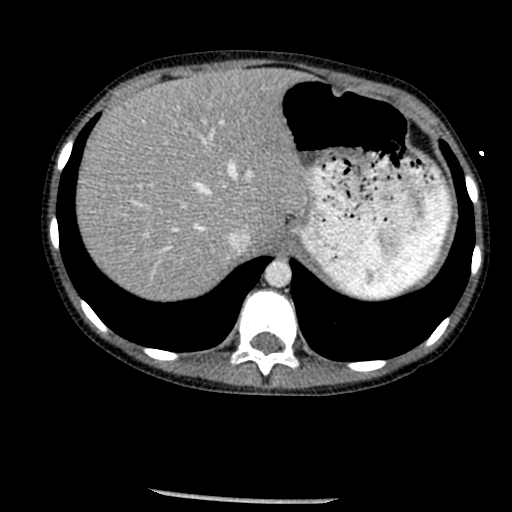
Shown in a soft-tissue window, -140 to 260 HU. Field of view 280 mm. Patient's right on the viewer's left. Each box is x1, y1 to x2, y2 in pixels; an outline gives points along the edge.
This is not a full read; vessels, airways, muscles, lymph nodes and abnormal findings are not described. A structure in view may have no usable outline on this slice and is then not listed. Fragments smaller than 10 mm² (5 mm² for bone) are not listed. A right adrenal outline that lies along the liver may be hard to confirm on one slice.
Transverse CT slice, female aged 8, with intravenous and oral contrast.
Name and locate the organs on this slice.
[{"structure": "right lung", "location": ["outline [90, 121, 93, 124, 77, 166, 73, 213, 83, 248, 98, 271, 111, 283, 140, 300, 174, 304, 201, 298, 240, 266, 263, 256, 269, 258, 243, 298, 232, 327, 215, 345, 191, 351, 171, 351, 132, 341, 109, 327, 72, 282, 60, 250, 56, 213, 58, 191, 74, 143]"]},
{"structure": "liver", "location": ["outline [248, 68, 285, 69, 318, 78, 291, 83, 281, 99, 281, 111, 304, 179, 303, 206, 273, 243, 239, 262, 202, 293, 173, 301, 159, 301, 128, 291, 113, 280, 91, 255, 78, 222, 80, 169, 96, 122, 114, 104, 159, 84]"]},
{"structure": "spinal canal", "location": ["x1=252 y1=333 x2=279 y2=353"]},
{"structure": "stomach", "location": ["outline [310, 82, 331, 84, 398, 109, 408, 120, 408, 144, 437, 164, 449, 186, 451, 217, 443, 246, 426, 274, 397, 295, 366, 300, 347, 294, 322, 270, 300, 240, 299, 231, 306, 216, 309, 189, 283, 104, 286, 93, 293, 86]"]},
{"structure": "left lung", "location": ["outline [443, 142, 461, 169, 473, 212, 469, 275, 458, 300, 424, 339, 402, 353, 383, 359, 326, 357, 307, 341, 300, 327, 292, 296, 291, 263, 294, 261, 302, 266, 332, 292, 366, 304, 396, 300, 429, 286, 448, 259, 460, 220, 458, 194, 452, 170, 442, 151]"]},
{"structure": "bones", "location": ["x1=50 y1=219 x2=57 y2=247", "x1=58 y1=142 x2=71 y2=169", "outline [83, 301, 88, 305, 103, 324, 105, 327, 104, 331, 97, 327, 85, 314, 81, 305]", "x1=145 y1=349 x2=175 y2=360", "outline [260, 291, 271, 291, 282, 296, 292, 308, 295, 336, 290, 348, 297, 361, 297, 365, 294, 367, 275, 362, 265, 374, 252, 359, 237, 363, 232, 362, 232, 356, 240, 345, 242, 312, 248, 298] with a hole [261, 331, 274, 333, 282, 341, 284, 349, 278, 353, 266, 355, 254, 347, 250, 340]", "x1=350 y1=360 x2=384 y2=371", "x1=427 y1=319 x2=448 y2=345", "x1=466 y1=177 x2=477 y2=201", "x1=472 y1=247 x2=480 y2=272"]},
{"structure": "skin surface", "location": ["outline [210, 50, 293, 52, 382, 72, 420, 90, 443, 113, 483, 190, 488, 259, 475, 305, 457, 338, 440, 356, 395, 381, 351, 393, 323, 396, 217, 393, 184, 387, 143, 373, 106, 352, 76, 324, 56, 286, 42, 237, 43, 197, 52, 156, 86, 106, 115, 78, 150, 60]"]}]